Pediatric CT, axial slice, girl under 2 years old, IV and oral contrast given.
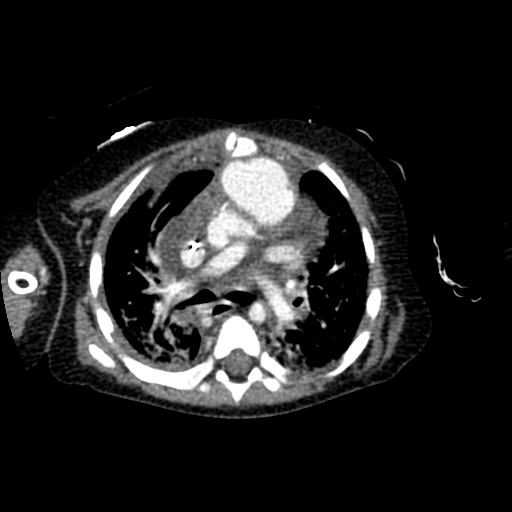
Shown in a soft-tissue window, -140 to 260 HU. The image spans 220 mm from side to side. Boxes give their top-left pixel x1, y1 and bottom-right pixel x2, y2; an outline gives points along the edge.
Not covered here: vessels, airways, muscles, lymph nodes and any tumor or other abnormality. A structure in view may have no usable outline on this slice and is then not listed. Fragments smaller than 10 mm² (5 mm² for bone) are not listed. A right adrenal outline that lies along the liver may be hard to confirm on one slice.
Anatomy:
| Structure | Location |
|---|---|
| Right lung | outline [195, 167, 207, 168, 212, 173, 210, 182, 162, 228, 149, 250, 149, 257, 157, 279, 154, 285, 158, 295, 154, 306, 156, 319, 162, 324, 195, 328, 201, 337, 201, 345, 190, 361, 163, 361, 139, 353, 118, 329, 104, 297, 103, 256, 114, 224, 144, 190, 174, 172]; 19.4 cm² |
| Esophagus | x1=206 y1=301 x2=236 y2=321 |
| Spinal canal | x1=225 y1=352 x2=252 y2=375 |
| Left lung | outline [320, 176, 338, 190, 355, 218, 367, 264, 367, 281, 363, 312, 351, 341, 339, 356, 315, 365, 287, 337, 311, 312, 310, 269, 318, 260, 328, 234, 326, 215, 303, 187]; 15.5 cm² |
| Bones | x1=8 y1=271 x2=37 y2=294; x1=89 y1=344 x2=113 y2=366; x1=90 y1=253 x2=101 y2=296; x1=96 y1=308 x2=113 y2=342; outline [147, 168, 148, 170, 128, 198, 114, 214, 110, 215, 112, 206, 120, 194, 138, 175]; outline [124, 356, 151, 368, 168, 372, 185, 371, 207, 362, 210, 359, 212, 360, 212, 363, 210, 370, 193, 387, 190, 389, 179, 389, 176, 387, 160, 383, 152, 383, 140, 379, 126, 365, 123, 360]; x1=214 y1=316 x2=259 y2=358; outline [264, 352, 286, 371, 283, 375, 285, 380, 279, 380, 279, 387, 274, 391, 269, 389, 261, 380, 253, 381, 244, 391, 241, 397, 238, 400, 235, 400, 232, 396, 232, 393, 221, 381, 219, 381, 216, 378, 217, 372, 220, 370, 223, 371, 227, 376, 228, 380, 236, 384, 243, 384, 247, 382, 248, 376, 254, 368, 257, 368, 260, 371, 262, 375, 261, 376, 264, 379, 274, 379, 276, 376, 263, 367, 261, 364, 261, 356]; x1=225 y1=135 x2=255 y2=157; outline [322, 163, 325, 163, 338, 176, 344, 185, 347, 192, 347, 196, 343, 194, 326, 174, 319, 168, 319, 165]; outline [365, 331, 368, 332, 369, 336, 359, 354, 351, 363, 341, 371, 334, 375, 329, 375, 331, 372, 341, 365, 344, 359, 344, 355, 349, 347, 355, 339]; x1=363 y1=228 x2=374 y2=261; x1=366 y1=288 x2=381 y2=318 |
| Skin surface | outline [175, 117, 238, 122, 276, 118, 309, 120, 351, 136, 372, 153, 391, 177, 399, 195, 407, 223, 413, 272, 430, 318, 425, 343, 404, 367, 380, 383, 304, 409, 270, 417, 232, 419, 181, 413, 71, 384, 22, 354, 1, 305, 1, 221, 29, 208, 55, 179, 115, 133, 143, 122]; x1=504 y1=235 x2=511 y2=263 |